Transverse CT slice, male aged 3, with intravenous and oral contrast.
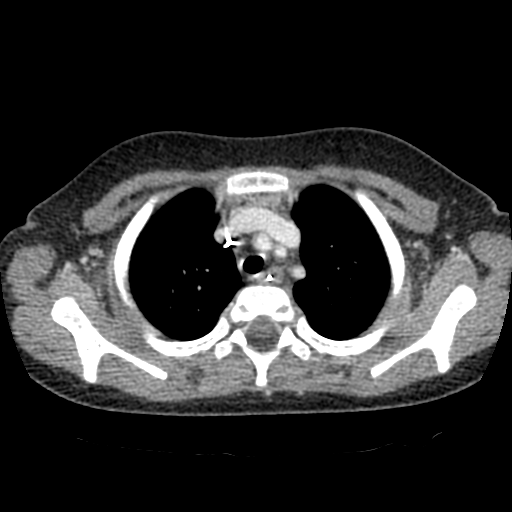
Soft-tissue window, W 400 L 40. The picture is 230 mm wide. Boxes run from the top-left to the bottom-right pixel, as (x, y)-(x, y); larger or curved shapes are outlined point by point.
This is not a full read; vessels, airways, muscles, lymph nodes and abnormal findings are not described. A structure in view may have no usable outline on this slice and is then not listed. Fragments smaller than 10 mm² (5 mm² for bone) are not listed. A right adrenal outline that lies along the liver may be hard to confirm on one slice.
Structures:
Right lung: outline (192, 190) (204, 192) (211, 199) (211, 238) (231, 252) (239, 285) (208, 331) (196, 337) (183, 338) (166, 332) (146, 315) (134, 294) (131, 274) (134, 251) (147, 226) (172, 200); area 22.4 cm². The vertebral canal is at outline (259, 319) (265, 319) (270, 321) (275, 326) (276, 329) (274, 340) (269, 345) (266, 346) (258, 346) (253, 343) (247, 333) (247, 328) (249, 325) (252, 322). Thymus: (249, 194)-(283, 208). Esophagus: (260, 266)-(284, 284). Left lung: outline (316, 188) (328, 188) (341, 194) (358, 210) (385, 267) (379, 306) (364, 327) (346, 337) (330, 336) (318, 330) (294, 292) (296, 286) (309, 276) (302, 257) (304, 235) (296, 213) (304, 195); area 20.1 cm². Bone at outline (63, 297) (70, 297) (74, 300) (91, 325) (103, 338) (121, 350) (161, 369) (166, 373) (166, 377) (164, 379) (156, 377) (125, 358) (106, 352) (99, 358) (97, 363) (95, 380) (92, 382) (88, 381) (83, 375) (83, 365) (74, 336) (67, 328) (56, 322) (51, 315) (55, 302); outline (151, 198) (154, 198) (156, 203) (151, 209) (147, 219) (133, 242) (128, 256) (125, 274) (122, 279) (123, 288) (128, 303) (124, 300) (116, 282) (114, 259) (122, 235) (136, 214); outline (223, 317) (228, 324) (227, 332) (207, 349) (199, 350) (188, 356) (165, 355) (155, 349) (147, 341) (147, 334) (152, 334) (158, 340) (162, 340) (165, 342) (187, 342) (197, 340) (211, 332) (218, 324) (220, 319); outline (286, 327) (290, 329) (298, 340) (307, 346) (310, 352) (309, 355) (307, 359) (302, 358) (291, 349) (292, 346) (290, 344) (281, 347) (277, 355) (267, 366) (265, 371) (266, 382) (264, 385) (258, 385) (256, 383) (256, 378) (258, 375) (257, 368) (238, 343) (231, 342) (230, 351) (219, 358) (215, 354) (216, 345) (226, 341) (237, 329) (243, 333) (247, 345) (254, 352) (258, 354) (268, 353) (277, 348) (281, 333); outline (253, 172) (265, 172) (283, 176) (287, 179) (287, 188) (274, 191) (262, 190) (242, 193) (228, 192) (227, 181) (229, 178) (238, 174); outline (253, 286) (270, 286) (281, 289) (288, 297) (289, 304) (293, 311) (292, 318) (290, 320) (278, 321) (267, 314) (258, 314) (250, 320) (240, 319) (234, 321) (230, 313) (236, 304) (238, 296) (244, 289); outline (302, 317) (314, 332) (324, 338) (335, 341) (347, 341) (361, 338) (368, 334) (371, 334) (380, 328) (385, 329) (378, 340) (369, 348) (356, 354) (337, 356) (331, 353) (318, 351) (299, 335) (297, 331) (297, 323) (298, 320); outline (357, 194) (364, 195) (376, 207) (385, 219) (399, 245) (403, 257) (404, 269) (401, 286) (398, 292) (395, 294) (392, 267) (386, 248) (375, 225) (360, 203); outline (461, 285) (465, 285) (473, 291) (476, 301) (456, 324) (447, 353) (448, 368) (442, 372) (439, 371) (433, 351) (428, 347) (424, 347) (404, 356) (374, 377) (371, 373) (371, 369) (374, 366) (409, 347) (426, 334) (446, 299). The body surface (skin) is at outline (326, 127) (369, 128) (400, 138) (476, 186) (510, 217) (510, 304) (489, 358) (474, 382) (433, 401) (392, 409) (171, 416) (107, 411) (81, 405) (49, 391) (32, 376) (1, 303) (2, 234) (16, 226) (100, 154) (141, 134) (191, 131) (225, 136) (264, 136).